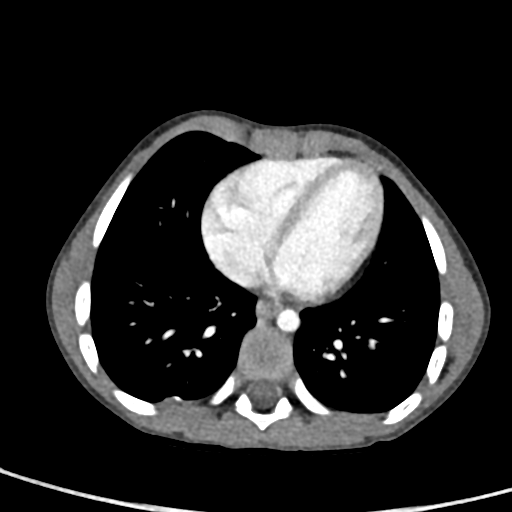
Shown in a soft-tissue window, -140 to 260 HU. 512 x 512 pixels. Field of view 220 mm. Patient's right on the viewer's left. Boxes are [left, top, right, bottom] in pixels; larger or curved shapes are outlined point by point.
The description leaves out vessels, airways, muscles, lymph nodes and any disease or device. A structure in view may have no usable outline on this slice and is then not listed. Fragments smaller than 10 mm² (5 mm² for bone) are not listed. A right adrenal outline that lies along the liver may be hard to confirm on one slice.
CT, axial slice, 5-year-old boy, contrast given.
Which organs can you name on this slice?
Spinal canal, right lung, left lung, heart and esophagus.
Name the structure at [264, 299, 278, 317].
Esophagus.
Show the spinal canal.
At [249, 380, 277, 408].
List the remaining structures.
- Right lung: outline 189,132 210,134 255,156 222,175 208,191 199,212 199,237 211,267 254,298 255,321 238,337 235,364 218,387 200,397 172,393 149,401 123,389 100,360 92,327 92,280 100,246 130,185 159,150 with a hole 214,294 224,304 209,314 207,309 215,304 with a hole 210,323 216,323 218,331 209,339 200,340 203,329 with a hole 168,327 178,330 160,344 158,336 with a hole 193,339 200,342 198,345 204,352 200,360 193,356 186,360 181,354 180,350 189,346
- Left lung: outline 385,178 392,181 407,200 429,244 439,284 435,340 420,380 396,405 375,412 338,409 318,399 307,388 294,361 294,340 302,325 301,312 339,299 359,280 370,263 384,220 382,181 with a hole 336,338 344,343 345,359 333,349 332,342
- Heart: outline 306,158 343,159 369,167 381,186 382,214 369,253 340,288 319,301 289,302 252,291 223,274 206,249 201,222 211,192 233,171 261,160
- Skeleton: [75, 282, 90, 324]; [79, 334, 97, 372]; outline 127,177 129,177 129,181 125,190 113,212 100,241 95,246 93,244 93,236 97,221 109,199 119,185; [114, 391, 155, 415]; [213, 377, 234, 403]; outline 243,394 249,400 251,410 257,414 273,413 278,402 282,398 285,398 287,400 291,409 286,417 277,419 263,429 260,429 253,421 239,413 236,409 236,402; [295, 379, 328, 414]; [384, 393, 420, 423]; outline 423,218 425,218 435,230 444,250 446,267 443,273 440,272 436,264 430,242 424,227 422,219; [427, 346, 446, 383]; [438, 302, 453, 340]
- Outer skin contour: outline 201,111 226,112 269,124 334,124 361,132 384,145 408,168 460,234 487,292 490,310 487,334 475,362 458,387 410,429 386,441 338,453 234,449 187,443 147,433 126,422 94,397 68,366 52,334 46,309 48,279 58,253 104,184 148,135 178,117